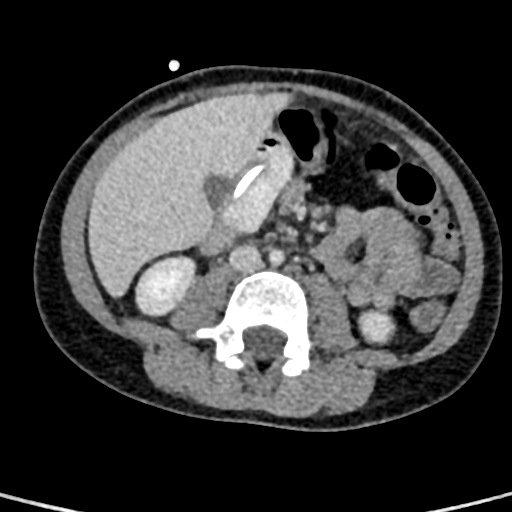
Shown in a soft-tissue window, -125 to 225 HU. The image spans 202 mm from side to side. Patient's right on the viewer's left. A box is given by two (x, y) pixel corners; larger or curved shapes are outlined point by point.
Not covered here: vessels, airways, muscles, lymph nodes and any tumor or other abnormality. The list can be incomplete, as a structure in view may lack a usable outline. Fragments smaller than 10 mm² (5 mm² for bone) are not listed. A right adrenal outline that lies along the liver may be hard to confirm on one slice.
Axial CT image, female, 7 years old, contrast given.
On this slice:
| Structure | Location |
|---|---|
| Liver | outline (271, 92) (288, 93) (292, 99) (275, 112) (239, 171) (233, 175) (210, 171) (199, 181) (201, 195) (211, 215) (206, 233) (189, 247) (146, 260) (137, 268) (125, 291) (117, 297) (111, 295) (97, 273) (89, 243) (91, 202) (108, 164) (145, 130) (176, 112) (212, 99) (246, 94) (260, 96) |
| Gallbladder | outline (212, 173) (224, 174) (228, 176) (232, 182) (232, 189) (227, 202) (216, 211) (212, 211) (208, 206) (201, 188) (202, 180) (208, 174) |
| Duodenum | (231, 162)-(267, 202) |
| Small intestine | outline (269, 131) (280, 137) (292, 155) (294, 174) (301, 178) (305, 185) (303, 194) (291, 206) (276, 201) (261, 225) (253, 232) (241, 233) (230, 248) (210, 255) (202, 254) (199, 244) (209, 233) (216, 215) (227, 205) (234, 203) (269, 166) (266, 160) (253, 158) (256, 148); outline (343, 205) (358, 211) (388, 206) (402, 212) (425, 236) (427, 243) (423, 253) (458, 270) (460, 281) (457, 288) (426, 297) (398, 294) (393, 307) (388, 310) (371, 304) (352, 305) (347, 299) (347, 285) (331, 279) (310, 254) (310, 250) (334, 229) (336, 210) |
| Large intestine | outline (311, 105) (328, 108) (338, 116) (337, 159) (328, 171) (318, 175) (305, 175) (302, 172) (280, 133) (276, 119) (278, 112) (284, 108) (300, 108); outline (375, 141) (388, 143) (403, 159) (421, 164) (434, 178) (441, 203) (460, 237) (459, 254) (455, 261) (435, 255) (431, 251) (434, 240) (432, 229) (420, 224) (408, 208) (399, 204) (389, 191) (378, 185) (374, 176) (363, 175) (361, 158) (367, 147); outline (426, 300) (438, 300) (443, 302) (446, 307) (446, 312) (442, 320) (433, 329) (430, 331) (422, 332) (417, 330) (411, 324) (408, 315) (416, 305) |
| Right kidney | outline (174, 257) (187, 257) (193, 261) (194, 270) (188, 288) (179, 301) (165, 313) (150, 315) (143, 312) (136, 302) (136, 288) (141, 277) (155, 264) |
| Left kidney | outline (366, 310) (382, 312) (391, 318) (394, 324) (394, 333) (390, 340) (384, 343) (377, 344) (370, 342) (363, 335) (359, 325) (359, 316) (362, 312) |
| Bones | outline (262, 272) (274, 272) (291, 279) (303, 293) (307, 312) (309, 364) (297, 375) (287, 375) (282, 370) (290, 359) (284, 355) (288, 336) (277, 327) (263, 323) (242, 330) (243, 349) (233, 355) (242, 363) (238, 368) (230, 368) (217, 358) (217, 341) (213, 337) (197, 335) (201, 329) (218, 326) (226, 315) (236, 287) (244, 279) |
| Skin surface | outline (226, 64) (315, 68) (370, 82) (394, 94) (418, 112) (469, 167) (481, 185) (497, 222) (503, 256) (503, 291) (491, 344) (473, 374) (452, 394) (410, 415) (345, 431) (319, 433) (212, 421) (147, 405) (107, 387) (73, 363) (52, 340) (36, 305) (32, 268) (40, 220) (58, 175) (76, 149) (113, 112) (138, 94) (188, 72) |